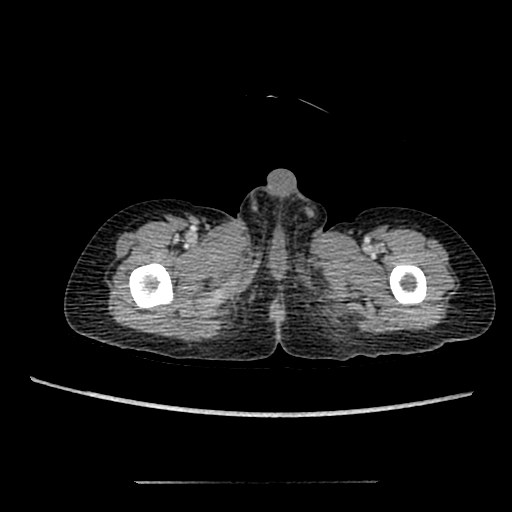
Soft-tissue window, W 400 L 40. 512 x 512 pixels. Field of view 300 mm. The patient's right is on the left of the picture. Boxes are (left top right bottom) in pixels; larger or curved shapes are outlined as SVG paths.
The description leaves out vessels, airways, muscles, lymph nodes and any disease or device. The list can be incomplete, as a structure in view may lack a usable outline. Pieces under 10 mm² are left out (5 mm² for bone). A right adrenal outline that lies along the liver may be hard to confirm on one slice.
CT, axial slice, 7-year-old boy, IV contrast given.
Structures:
[{"structure": "upper right femur", "location": ["(128 263 172 307)"]},
{"structure": "upper left femur", "location": ["(389 265 426 303)"]},
{"structure": "body surface (skin)", "location": ["outline M279 170L288 172L301 190L334 222H344L371 208L392 206L425 212L449 225L474 251L491 281L495 307L488 327L472 339L451 343L430 353L327 361L276 352L256 361L236 362L175 359L123 349L85 337L69 325L64 312V298L70 275L90 239L113 215L133 204L159 199L182 200L230 212L268 176Z"]}]